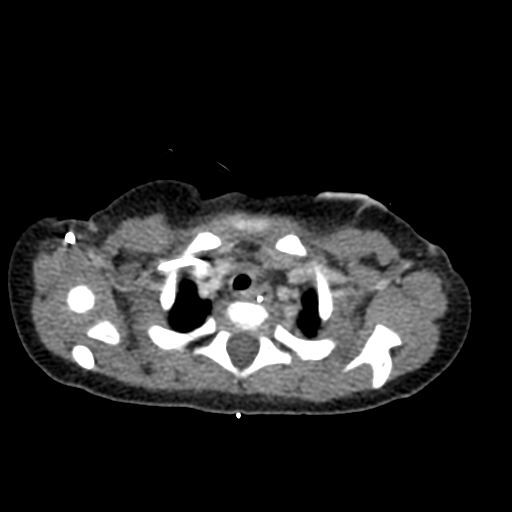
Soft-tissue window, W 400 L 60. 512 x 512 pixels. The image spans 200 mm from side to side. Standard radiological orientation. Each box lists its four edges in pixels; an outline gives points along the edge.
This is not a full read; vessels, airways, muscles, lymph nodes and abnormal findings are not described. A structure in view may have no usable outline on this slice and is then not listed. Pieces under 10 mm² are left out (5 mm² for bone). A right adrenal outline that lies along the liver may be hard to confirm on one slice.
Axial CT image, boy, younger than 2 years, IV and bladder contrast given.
Anatomy:
| Organ or tissue | Where |
|---|---|
| Vertebral canal | outline (235, 332) (249, 332) (259, 342) (257, 354) (251, 363) (245, 367) (237, 366) (231, 360) (228, 354) (226, 342) (228, 338) |
| Right lung | outline (185, 281) (190, 282) (194, 286) (196, 295) (202, 301) (207, 301) (209, 303) (209, 310) (198, 325) (186, 331) (181, 331) (172, 324) (171, 314) (172, 309) (180, 294) (182, 284) |
| Left lung | outline (308, 290) (312, 290) (315, 294) (317, 302) (317, 315) (319, 318) (319, 325) (314, 335) (312, 336) (307, 336) (298, 326) (299, 314) (302, 309) (302, 296) |
| Esophagus | left=238, top=281, right=273, bottom=307 |
| Bone | left=67, top=285, right=94, bottom=312; left=72, top=345, right=93, bottom=368; left=88, top=321, right=119, bottom=344; outline (210, 318) (212, 318) (215, 322) (215, 329) (212, 332) (198, 335) (190, 339) (180, 348) (177, 349) (164, 349) (160, 347) (153, 341) (148, 332) (152, 326) (156, 325) (179, 334) (189, 334) (200, 328); left=160, top=269, right=176, bottom=309; left=181, top=232, right=221, bottom=259; outline (222, 330) (229, 333) (225, 343) (225, 350) (227, 352) (231, 364) (238, 372) (236, 374) (210, 357) (202, 353) (196, 353) (196, 350) (208, 346); outline (236, 302) (248, 302) (253, 304) (259, 304) (267, 313) (267, 316) (254, 329) (244, 329) (234, 322) (228, 315) (228, 308) (231, 304); outline (262, 336) (266, 337) (278, 350) (288, 354) (291, 358) (289, 363) (268, 364) (246, 375) (241, 375) (240, 374) (253, 363) (258, 354) (260, 348) (260, 338); outline (279, 325) (296, 338) (310, 341) (327, 339) (330, 340) (334, 344) (334, 346) (327, 355) (320, 359) (302, 359) (296, 351) (276, 338) (274, 333) (277, 326); left=276, top=235, right=305, bottom=255; left=314, top=266, right=332, bottom=319; outline (378, 324) (395, 333) (401, 342) (398, 345) (392, 346) (388, 350) (389, 357) (391, 359) (390, 372) (385, 381) (380, 386) (375, 387) (372, 381) (373, 369) (369, 363) (364, 362) (349, 369) (346, 369) (346, 367) (362, 352) (366, 342) |
| Body surface (skin) | outline (164, 179) (178, 180) (210, 192) (235, 188) (274, 192) (356, 192) (381, 203) (441, 249) (465, 282) (471, 301) (470, 319) (458, 353) (443, 372) (417, 392) (373, 408) (341, 414) (222, 414) (136, 404) (104, 398) (52, 378) (27, 353) (10, 310) (5, 276) (14, 245) (21, 234) (39, 220) (84, 217) (134, 187) |